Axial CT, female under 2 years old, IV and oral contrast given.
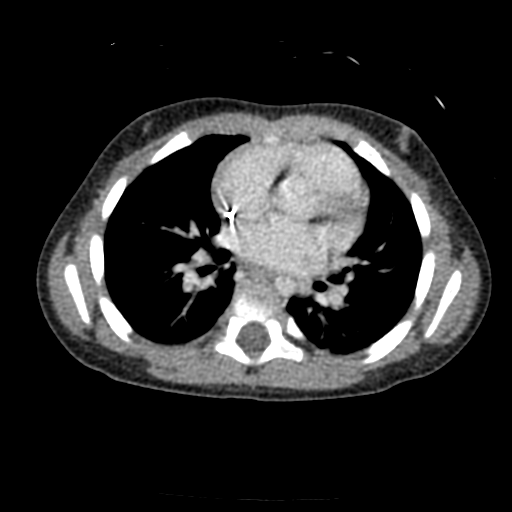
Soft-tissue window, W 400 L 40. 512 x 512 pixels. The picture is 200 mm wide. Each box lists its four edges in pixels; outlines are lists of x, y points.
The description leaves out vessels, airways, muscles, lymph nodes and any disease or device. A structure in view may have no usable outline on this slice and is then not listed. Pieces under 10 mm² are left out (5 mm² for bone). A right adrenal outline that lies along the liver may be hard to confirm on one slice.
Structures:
[{"structure": "spinal canal", "location": ["left=238, top=325, right=267, bottom=352"]},
{"structure": "right lung", "location": ["outline (211, 135) (244, 138) (222, 157) (211, 175) (209, 196) (219, 225) (212, 231) (207, 226) (202, 228) (190, 218) (187, 231) (175, 227) (174, 232) (190, 240) (204, 238) (210, 247) (200, 245) (187, 260) (173, 264) (166, 271) (173, 277) (179, 275) (180, 291) (189, 296) (189, 303) (198, 294) (215, 288) (220, 279) (230, 284) (229, 300) (204, 331) (169, 340) (155, 339) (131, 324) (110, 293) (105, 269) (106, 230) (124, 192) (144, 171)"], "area": "25.3 cm²"},
{"structure": "left lung", "location": ["outline (354, 156) (368, 162) (403, 194) (419, 232) (421, 260) (413, 296) (401, 317) (367, 345) (342, 352) (310, 339) (288, 311) (287, 305) (294, 297) (306, 299) (315, 306) (321, 318) (339, 310) (356, 275) (355, 267) (368, 263) (350, 253) (364, 231) (371, 199) (370, 188)"], "area": "16.9 cm²"},
{"structure": "heart", "location": ["outline (294, 141) (325, 142) (343, 151) (359, 170) (368, 196) (363, 226) (350, 248) (327, 265) (303, 272) (273, 269) (240, 254) (224, 231) (214, 199) (217, 176) (233, 156) (253, 146)"], "area": "24.9 cm²"},
{"structure": "thymus", "location": ["left=211, top=144, right=247, bottom=188"]},
{"structure": "esophagus", "location": ["left=240, top=263, right=270, bottom=278"]},
{"structure": "right nipple region", "location": ["left=142, top=119, right=151, bottom=135"]},
{"structure": "left nipple region", "location": ["left=397, top=126, right=410, bottom=153"]},
{"structure": "bones", "location": ["left=64, top=264, right=89, bottom=322", "left=89, top=235, right=103, bottom=283", "left=100, top=298, right=130, bottom=341", "left=102, top=178, right=125, bottom=217", "left=151, top=132, right=190, bottom=162", "outline (242, 297) (251, 305) (255, 305) (257, 308) (263, 308) (263, 312) (267, 314) (265, 317) (267, 320) (273, 319) (280, 325) (283, 338) (301, 351) (302, 357) (300, 360) (274, 357) (266, 361) (259, 361) (271, 343) (271, 339) (265, 324) (256, 319) (249, 320) (242, 325) (234, 340) (249, 359) (249, 362) (244, 363) (238, 361) (229, 355) (220, 353) (215, 348) (217, 344) (224, 340) (230, 318) (237, 314) (235, 305)", "left=287, top=318, right=301, bottom=336", "left=354, top=141, right=389, bottom=174", "outline (405, 321) (409, 321) (411, 323) (403, 338) (382, 357) (375, 361) (365, 362) (365, 360) (370, 356) (370, 348) (396, 326)", "left=411, top=193, right=430, bottom=235", "left=416, top=252, right=434, bottom=307", "outline (456, 271) (458, 271) (460, 274) (459, 288) (445, 309) (435, 329) (430, 335) (426, 336) (426, 332) (436, 314) (444, 290) (450, 278)"]},
{"structure": "skin surface", "location": ["outline (203, 97) (271, 104) (349, 104) (389, 116) (413, 130) (439, 162) (471, 216) (487, 254) (491, 278) (489, 300) (479, 326) (465, 346) (437, 370) (388, 389) (361, 396) (309, 401) (212, 398) (160, 391) (118, 381) (76, 359) (53, 333) (38, 297) (37, 267) (46, 238) (97, 157) (125, 126) (161, 106)"]}]